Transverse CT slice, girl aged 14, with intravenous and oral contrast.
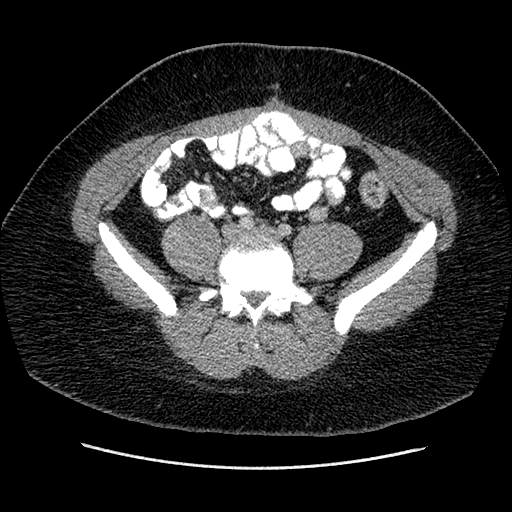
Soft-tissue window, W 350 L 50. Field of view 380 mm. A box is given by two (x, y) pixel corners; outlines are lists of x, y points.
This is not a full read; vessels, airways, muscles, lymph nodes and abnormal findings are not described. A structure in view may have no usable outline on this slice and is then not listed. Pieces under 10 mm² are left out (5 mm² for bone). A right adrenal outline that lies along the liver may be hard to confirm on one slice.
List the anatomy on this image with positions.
Small bowel: outline (264, 110) (286, 112) (307, 134) (345, 150) (347, 187) (337, 202) (323, 202) (306, 211) (278, 211) (271, 206) (273, 196) (291, 193) (305, 183) (311, 169) (308, 158) (300, 160) (286, 173) (268, 176) (246, 165) (234, 170) (225, 169) (200, 146) (193, 145) (180, 161) (170, 167) (166, 190) (172, 194) (189, 182) (206, 183) (215, 189) (222, 202) (255, 210) (248, 215) (223, 220) (212, 220) (199, 210) (181, 212) (163, 220) (150, 210) (142, 198) (140, 185) (146, 170) (163, 150) (182, 138) (238, 131). Large bowel: (358, 171)-(388, 208). Bone at outline (101, 223) (108, 227) (108, 230) (114, 235) (136, 263) (153, 277) (172, 297) (176, 308) (175, 313) (167, 315) (164, 313) (148, 294) (117, 264) (102, 241) (98, 227); (200, 290)-(215, 300); outline (272, 246) (281, 248) (290, 257) (293, 267) (292, 283) (309, 295) (311, 300) (306, 304) (293, 300) (290, 302) (290, 308) (279, 314) (266, 306) (255, 324) (244, 306) (238, 313) (230, 316) (229, 311) (222, 307) (221, 283) (226, 283) (226, 279) (219, 271) (222, 258) (231, 249) (238, 248) (236, 250) (238, 253) (253, 253) (261, 249) (272, 250) with a hole (241, 290) (268, 290) (270, 294) (254, 309) (240, 294); outline (430, 222) (436, 229) (433, 244) (397, 281) (367, 302) (354, 315) (346, 331) (341, 333) (335, 327) (334, 321) (341, 301) (385, 273) (403, 255) (418, 233). Body surface (skin) at outline (225, 42) (321, 46) (379, 60) (407, 75) (434, 96) (493, 164) (510, 219) (510, 293) (491, 354) (475, 386) (462, 401) (428, 417) (360, 435) (222, 435) (165, 429) (111, 417) (55, 393) (28, 371) (1, 293) (2, 220) (50, 151) (124, 83) (167, 56) (189, 48).